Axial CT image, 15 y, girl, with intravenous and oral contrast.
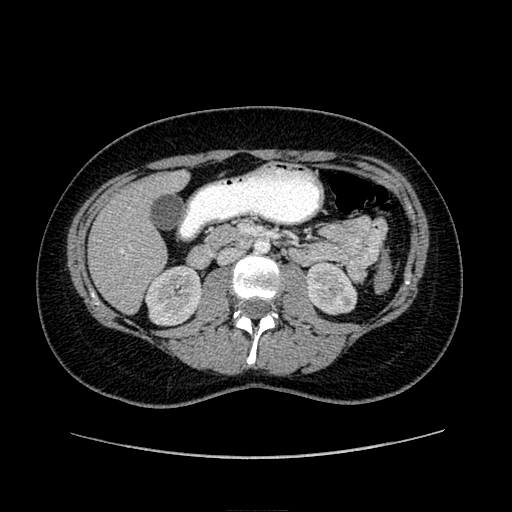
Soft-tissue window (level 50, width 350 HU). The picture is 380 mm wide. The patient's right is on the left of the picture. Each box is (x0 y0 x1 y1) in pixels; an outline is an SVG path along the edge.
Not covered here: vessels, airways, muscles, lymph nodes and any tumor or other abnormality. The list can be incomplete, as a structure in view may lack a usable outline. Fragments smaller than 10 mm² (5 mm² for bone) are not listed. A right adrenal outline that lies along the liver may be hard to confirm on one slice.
On this slice:
[{"structure": "liver", "location": ["outline M181 169L190 174L185 186L176 192H164L149 203L148 216L165 244L167 258L163 268L145 289L138 310L128 315L114 307L92 279L87 253L90 231L102 208L123 187L155 173Z"]},
{"structure": "right kidney", "location": ["outline M174 266H187L197 273L200 281L199 300L194 311L184 321L174 325L155 323L150 319L145 296L154 279L163 271Z"]},
{"structure": "gallbladder", "location": ["(150 193 183 229)"]},
{"structure": "stomach", "location": ["outline M270 161L301 164L316 174L323 200L312 217L299 224H285L247 213L210 222L190 241L179 239L177 228L184 218L189 199L197 190L211 182L243 176Z"]},
{"structure": "duodenum", "location": ["outline M223 226L236 228L249 234H253L255 236V239L251 246L248 248H244L236 244H227L221 246L216 251L211 261L202 268H197L190 265L188 263V256L192 250L213 232Z"]},
{"structure": "small bowel", "location": ["outline M360 215L382 218L386 222L385 237L379 246L377 257L368 266L363 283L352 281L345 268L335 261L323 260L303 267L290 255L288 249L291 247L324 243L325 240L317 234L322 225Z"]},
{"structure": "left kidney", "location": ["(307 262 356 314)"]},
{"structure": "large bowel", "location": ["(326 170 391 216)", "(373 246 393 294)"]},
{"structure": "bone", "location": ["(234 257 277 277)", "outline M241 280L243 281L242 282L245 288L253 287L260 288L262 290L268 289L273 292V295L269 298H262L258 295H254L249 298L242 297L237 293L235 288V281L239 282Z", "(236 316 252 332)", "(247 338 257 364)", "outline M268 315L272 318L274 325L271 328L265 329L258 335L260 320Z"]},
{"structure": "body surface (skin)", "location": ["outline M239 106L320 110L374 126L401 143L436 185L451 215L459 243L463 274L461 308L457 325L442 356L412 386L384 399L357 404L330 403L258 387L224 393L179 407H140L88 388L75 379L52 352L38 313L36 268L48 220L75 175L101 149L140 126L188 112Z"]}]